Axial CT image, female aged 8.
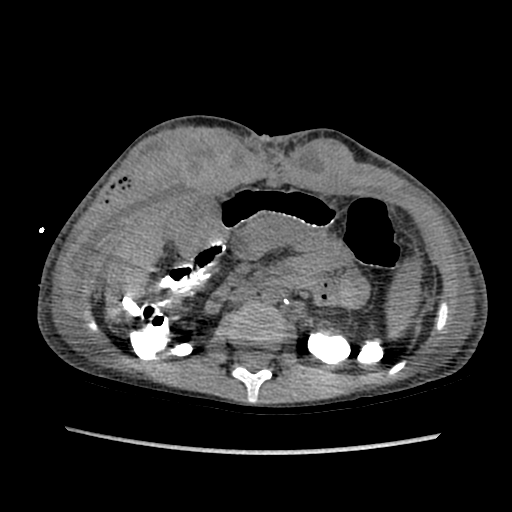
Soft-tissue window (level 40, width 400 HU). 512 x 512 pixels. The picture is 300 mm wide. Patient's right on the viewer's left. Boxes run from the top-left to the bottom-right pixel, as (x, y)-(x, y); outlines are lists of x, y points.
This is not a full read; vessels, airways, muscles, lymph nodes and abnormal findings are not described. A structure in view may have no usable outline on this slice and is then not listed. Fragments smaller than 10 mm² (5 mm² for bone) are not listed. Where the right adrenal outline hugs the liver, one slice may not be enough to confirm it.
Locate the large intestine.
Outline (243, 187) (304, 190) (327, 200) (338, 216) (330, 226) (319, 228) (291, 217) (263, 212) (237, 226) (208, 281) (174, 326) (175, 332) (195, 347) (194, 351) (185, 356) (139, 359) (130, 346) (127, 331) (130, 323) (142, 314) (144, 297) (168, 266) (187, 261) (220, 231) (221, 202); (307, 331)-(350, 363); outline (358, 196) (372, 196) (387, 203) (402, 250) (401, 257) (394, 267) (376, 268) (364, 265) (343, 244) (341, 236) (346, 212) (350, 203); (356, 339)-(383, 363).
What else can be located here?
Spinal canal: (235, 345)-(271, 371)
Liver: outline (165, 207) (167, 210) (162, 227) (159, 254) (146, 272) (136, 292) (125, 294) (119, 312) (110, 317) (106, 311) (105, 264) (117, 245) (136, 225)
Spleen: (386, 254)-(423, 337)
Duodenum: outline (232, 275) (236, 277) (237, 282) (225, 297) (221, 309) (216, 313) (208, 313) (204, 311) (204, 304) (211, 293) (225, 279)
Small intestine: outline (198, 193) (210, 193) (215, 197) (219, 228) (198, 245) (187, 258) (184, 258) (178, 249) (164, 238) (164, 228) (172, 204) (181, 198); outline (263, 214) (287, 218) (336, 237) (369, 282) (371, 293) (365, 305) (359, 309) (318, 305) (307, 291) (257, 286) (252, 275) (261, 265) (235, 254) (231, 250) (231, 239) (238, 228)
Bones: outline (238, 367) (244, 368) (251, 374) (255, 374) (263, 369) (268, 370) (271, 373) (271, 376) (265, 379) (259, 385) (254, 401) (251, 401) (249, 399) (247, 385) (242, 380) (233, 375) (234, 370); (390, 362)-(403, 374); (437, 304)-(446, 329)
Skin surface: outline (197, 114) (232, 120) (270, 137) (314, 128) (335, 130) (390, 160) (428, 188) (461, 227) (485, 282) (485, 327) (465, 364) (452, 375) (390, 395) (319, 407) (260, 409) (133, 387) (94, 377) (63, 361) (46, 342) (36, 314) (42, 270) (58, 233) (90, 189) (139, 136) (167, 120)